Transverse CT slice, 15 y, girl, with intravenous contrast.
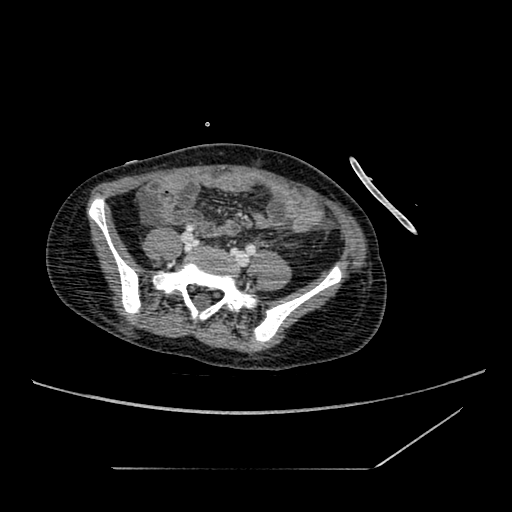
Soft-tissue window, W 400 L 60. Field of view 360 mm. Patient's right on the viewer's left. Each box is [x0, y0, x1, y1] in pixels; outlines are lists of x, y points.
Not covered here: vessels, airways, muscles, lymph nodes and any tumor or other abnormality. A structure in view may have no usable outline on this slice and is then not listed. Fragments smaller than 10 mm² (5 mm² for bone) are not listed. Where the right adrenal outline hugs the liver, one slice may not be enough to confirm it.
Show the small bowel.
Outline 225,170 251,172 295,186 301,195 316,198 323,206 323,214 315,224 302,231 294,231 290,221 255,228 252,214 259,213 266,218 265,208 272,198 265,186 257,183 250,190 233,193 201,183 192,208 198,209 206,220 217,227 228,219 236,221 241,227 240,232 231,236 202,237 192,221 180,225 165,223 160,216 162,205 158,196 146,189 151,180 167,174; area 30.9 cm².
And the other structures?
- Bone: outline 96,199 103,200 103,214 105,225 114,249 120,258 137,275 138,298 140,305 137,311 133,313 126,311 122,302 122,284 116,259 102,229 89,214 89,209 93,201; outline 188,264 193,264 199,270 208,274 222,277 229,276 239,292 247,294 255,300 252,306 248,307 242,305 236,310 230,308 227,303 224,303 216,311 202,319 200,318 200,314 220,301 225,293 219,288 189,283 185,288 189,299 197,310 197,315 193,317 192,311 178,289 166,292 163,289 157,288 154,282 154,277 160,273 175,273; outline 336,266 339,269 341,275 339,281 315,293 294,308 282,320 275,333 269,339 265,341 260,341 256,338 254,330 265,319 267,315 266,312 268,310 277,305 295,299 312,290 319,285
- Body surface (skin): outline 217,143 255,146 298,158 328,176 362,208 377,239 386,295 379,326 360,349 326,363 281,371 217,367 140,347 116,337 80,316 58,296 48,275 46,245 56,214 79,185 100,172 127,162 190,146